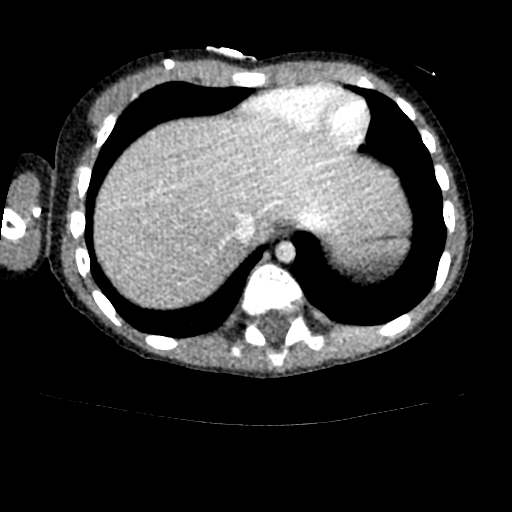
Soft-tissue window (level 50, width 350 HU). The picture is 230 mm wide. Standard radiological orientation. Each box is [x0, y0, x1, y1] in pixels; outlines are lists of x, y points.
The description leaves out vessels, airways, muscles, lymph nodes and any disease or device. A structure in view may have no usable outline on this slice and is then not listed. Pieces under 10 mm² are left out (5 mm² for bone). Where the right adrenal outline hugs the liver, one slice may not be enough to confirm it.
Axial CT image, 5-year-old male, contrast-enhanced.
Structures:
[{"structure": "right lung", "location": ["outline 171,82 183,82 203,88 246,88 249,93 222,111 183,114 161,120 135,137 118,154 103,176 93,198 90,244 92,252 87,242 88,189 100,151 121,115 133,102", "outline 258,249 261,249 260,255 248,271 237,301 225,318 208,331 184,337 150,333 133,326 117,311 92,274 92,254 110,285 130,304 154,312 180,311 201,304 215,295"]},
{"structure": "liver", "location": ["outline 192,117 238,117 258,129 322,152 358,154 386,166 404,193 411,215 411,232 408,235 332,242 322,239 295,219 281,217 270,225 267,237 204,298 173,308 149,308 131,301 108,278 96,254 94,219 98,196 113,166 138,138 166,122"]},
{"structure": "heart", "location": ["outline 303,83 338,86 365,101 369,119 358,147 349,152 325,151 258,127 238,112 240,103 253,94"]},
{"structure": "spinal canal", "location": ["outline 271,312 281,314 287,320 288,325 286,334 282,338 273,341 263,336 259,329 260,319 265,314"]},
{"structure": "esophagus", "location": ["[273, 219, 295, 237]"]},
{"structure": "left lung", "location": ["outline 358,89 372,90 388,98 417,131 439,187 445,227 443,248 428,291 411,308 380,323 351,323 331,317 306,296 294,270 298,252 293,238 301,232 313,237 321,259 332,275 355,292 363,293 387,284 400,274 412,254 416,223 412,202 398,170 367,149 372,112"]},
{"structure": "spleen", "location": ["outline 388,239 399,239 401,240 401,244 387,259 368,269 357,272 345,272 337,269 331,261 330,247 334,243"]},
{"structure": "skeleton", "location": ["outline 5,209 10,209 17,214 25,224 24,233 16,239 7,238 2,234 2,220", "[70, 211, 85, 237]", "[75, 248, 89, 275]", "[77, 167, 90, 196]", "[93, 291, 119, 325]", "[96, 116, 114, 147]", "[146, 335, 176, 349]", "[233, 72, 264, 85]", "[233, 348, 239, 355]", "outline 265,265 272,265 287,273 298,286 301,294 298,298 289,302 290,307 286,305 280,308 270,307 262,312 252,314 243,307 246,289 253,273", "[246, 325, 264, 345]", "[269, 350, 286, 365]", "outline 298,318 302,320 310,336 320,336 323,339 322,345 319,349 312,348 303,340 296,341 289,345 286,344 286,335 292,322", "[357, 77, 372, 87]", "[379, 314, 409, 336]", "[397, 98, 414, 119]", "[422, 130, 435, 152]", "[435, 252, 450, 290]", "[436, 165, 449, 190]", "[443, 201, 454, 231]"]},
{"structure": "outer skin contour", "location": ["outline 204,47 234,54 253,63 262,57 302,51 333,51 362,56 401,76 428,106 463,172 471,203 472,236 467,264 457,289 446,305 412,337 377,355 298,375 256,378 201,371 144,357 122,346 82,315 47,273 39,272 19,279 1,278 1,205 20,163 29,156 50,151 68,114 80,98 117,68 154,52"]}]